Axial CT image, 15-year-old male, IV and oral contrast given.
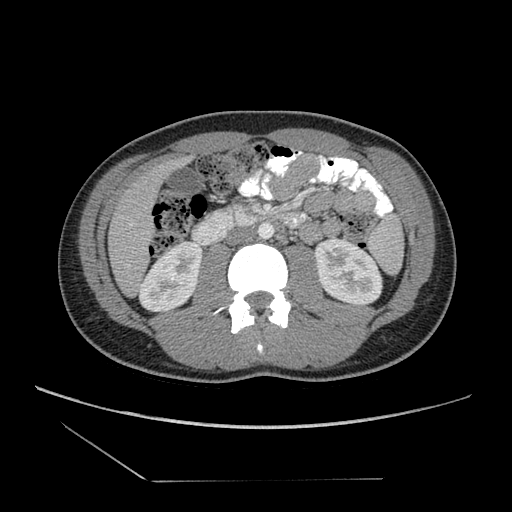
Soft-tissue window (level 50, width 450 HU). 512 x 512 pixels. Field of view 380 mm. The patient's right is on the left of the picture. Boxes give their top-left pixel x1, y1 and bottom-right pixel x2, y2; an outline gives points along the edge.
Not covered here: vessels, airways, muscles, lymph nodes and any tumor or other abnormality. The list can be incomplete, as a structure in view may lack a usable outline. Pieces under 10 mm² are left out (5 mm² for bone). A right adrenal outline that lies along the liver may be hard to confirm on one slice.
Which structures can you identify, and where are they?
Liver: outline [193, 154, 195, 156, 188, 162, 165, 176, 155, 195, 150, 209, 152, 231, 147, 247, 147, 264, 135, 294, 128, 297, 118, 286, 108, 254, 108, 227, 114, 208, 126, 189, 142, 174, 162, 163]
Gallbladder: x1=167 y1=167 x2=200 y2=193
Spleen: x1=368 y1=213 x2=404 y2=275
Duodenum: outline [228, 205, 243, 206, 260, 212, 302, 211, 307, 215, 308, 223, 302, 228, 292, 228, 275, 218, 265, 218, 249, 225, 233, 227, 219, 240, 213, 243, 204, 244, 194, 240, 191, 235, 194, 226, 207, 215]
Small intestine: outline [271, 144, 357, 161, 380, 183, 394, 209, 382, 217, 370, 210, 349, 212, 341, 219, 337, 235, 307, 244, 298, 231, 320, 220, 305, 211, 304, 202, 315, 194, 335, 191, 339, 187, 325, 183, 305, 185, 285, 201, 241, 196, 238, 193, 240, 184, 267, 160]
Large intestine: outline [259, 139, 264, 140, 268, 146, 265, 156, 226, 196, 204, 212, 183, 239, 154, 258, 149, 252, 154, 235, 151, 210, 160, 190, 168, 188, 183, 197, 194, 196, 200, 190, 201, 179, 189, 164, 199, 155, 227, 152]; x1=341 y1=212 x2=378 y2=249
Right kidney: outline [188, 241, 196, 243, 202, 251, 197, 281, 192, 293, 184, 303, 177, 307, 164, 311, 146, 309, 139, 300, 139, 291, 145, 276, 163, 254, 174, 246]
Left kidney: outline [334, 238, 350, 242, 367, 253, 374, 261, 382, 280, 381, 291, 374, 301, 367, 304, 348, 303, 332, 296, 323, 288, 320, 283, 315, 248, 320, 242]
Bones: outline [245, 246, 270, 246, 277, 250, 284, 260, 287, 280, 282, 292, 289, 305, 287, 324, 284, 327, 269, 318, 272, 313, 270, 304, 273, 296, 267, 291, 257, 290, 244, 297, 253, 322, 235, 333, 232, 331, 230, 306, 236, 292, 230, 286, 228, 269, 233, 257]
Skin surface: outline [230, 110, 293, 110, 346, 120, 393, 139, 424, 169, 451, 225, 455, 245, 455, 279, 440, 323, 408, 357, 373, 373, 334, 381, 295, 381, 259, 376, 230, 383, 198, 383, 160, 377, 117, 363, 91, 345, 75, 327, 60, 290, 58, 249, 66, 216, 85, 181, 111, 154, 140, 136, 187, 118]